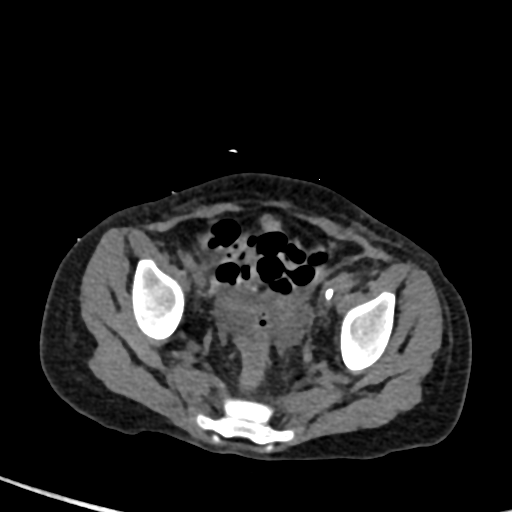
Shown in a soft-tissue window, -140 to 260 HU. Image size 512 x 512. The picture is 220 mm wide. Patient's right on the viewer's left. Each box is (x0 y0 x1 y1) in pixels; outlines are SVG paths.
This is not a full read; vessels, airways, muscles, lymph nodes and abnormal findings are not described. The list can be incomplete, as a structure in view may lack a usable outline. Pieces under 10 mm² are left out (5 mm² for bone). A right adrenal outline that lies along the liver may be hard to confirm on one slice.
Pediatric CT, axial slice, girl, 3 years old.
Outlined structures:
- Small bowel: outline M222 217L234 218L253 232L280 230L304 248H325L329 252V260L319 276L305 287L298 286L287 275L263 285L252 283L241 276L242 267L237 261L223 258L214 264L210 259V221Z
- Large bowel: (196 222 210 253); outline M222 261H230L237 263L240 268L239 277L242 280L249 281L247 288L249 300L246 303L224 301L218 299L217 293L219 286L214 277L213 272L214 268Z; outline M284 277L288 278L293 284V294L291 298L285 304L275 306L271 309L270 316L273 324L271 328L257 325L254 322L255 318L264 309L266 305L258 300V295L266 290V287L269 283Z
- Bladder: (250 285 257 293); (261 219 281 230)
- Rectum: outline M252 326L265 329L269 335L268 366L265 381L261 389L256 393L244 395L237 386L243 369L242 358L231 338L233 334L246 330Z
- Uterus with cervix: (228 303 263 312)
- Bone: outline M145 259L151 260L161 272L175 281L183 296V309L178 324L167 337L162 339L147 335L138 325L134 314L132 300L134 277L138 263Z; outline M228 401L250 402L265 406L271 412L263 425L277 432L290 430L293 436L284 441L275 440L258 443L242 435L227 437L213 429L204 428L198 423L197 418L199 415L214 421L226 418L225 405Z; outline M383 292H389L394 296L392 326L387 343L373 363L359 370H352L345 364L341 353V332L344 319L350 310L376 298Z
- Body surface (skin): outline M244 172L289 176L327 187L412 240L440 266L463 302L471 333V367L465 400L457 421L442 439L424 447L373 459L258 461L214 453L165 435L110 429L79 413L51 386L40 360L42 316L52 280L72 246L95 225L120 210L214 178Z